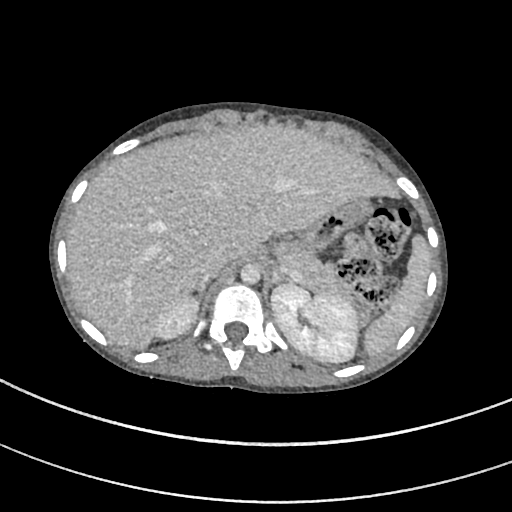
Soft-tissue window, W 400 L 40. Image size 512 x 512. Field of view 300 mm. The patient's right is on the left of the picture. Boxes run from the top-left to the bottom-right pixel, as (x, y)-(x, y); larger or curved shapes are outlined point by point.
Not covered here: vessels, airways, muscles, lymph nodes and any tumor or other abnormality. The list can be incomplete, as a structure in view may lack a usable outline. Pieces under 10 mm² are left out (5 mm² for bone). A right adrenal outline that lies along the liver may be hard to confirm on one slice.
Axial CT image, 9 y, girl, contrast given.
Outlined structures:
- Liver: outline (248, 124) (294, 128) (341, 143) (370, 160) (393, 181) (401, 194) (396, 197) (358, 194) (339, 203) (303, 230) (280, 229) (274, 232) (247, 255) (211, 272) (193, 289) (165, 299) (152, 316) (151, 336) (146, 344) (135, 348) (118, 345) (85, 314) (69, 280) (70, 224) (88, 187) (111, 162) (140, 148) (183, 134)
- Right kidney: (153, 296)-(199, 339)
- Right adrenal gland: outline (217, 273) (219, 273) (219, 276) (202, 308) (201, 301) (198, 296) (199, 289) (202, 283) (207, 278)
- Spinal canal: (225, 322)-(247, 339)
- Left kidney: outline (283, 283) (300, 286) (315, 295) (338, 296) (355, 310) (359, 331) (355, 354) (351, 359) (340, 363) (314, 359) (298, 351) (286, 339) (276, 324) (271, 308) (272, 291)
- Pancreas: outline (285, 242) (294, 243) (326, 266) (331, 267) (333, 277) (367, 310) (370, 319) (364, 327) (361, 327) (360, 314) (352, 302) (342, 295) (331, 291) (311, 290) (298, 271) (283, 263) (278, 258) (276, 249) (278, 245)
- Stomach: outline (360, 196) (366, 199) (368, 205) (364, 219) (356, 227) (345, 232) (326, 247) (319, 250) (311, 250) (302, 246) (293, 238) (295, 234) (305, 232) (312, 228) (338, 207)
- Large intestine: outline (382, 205) (407, 207) (412, 218) (412, 229) (400, 256) (385, 269) (399, 278) (399, 289) (389, 306) (375, 316) (338, 279) (334, 268) (343, 254) (345, 236) (349, 232) (361, 233) (372, 210)
- Spleen: outline (416, 235) (421, 236) (427, 242) (432, 257) (432, 265) (419, 313) (387, 351) (368, 354) (364, 350) (366, 330) (374, 320) (390, 309) (404, 286) (413, 247) (412, 240)
- Bones: (57, 241)-(66, 271); (72, 181)-(87, 202); (81, 320)-(106, 344); (113, 140)-(138, 154); (135, 353)-(157, 362); (194, 322)-(203, 335); outline (232, 286) (245, 286) (254, 292) (261, 307) (263, 318) (261, 326) (263, 331) (266, 331) (266, 326) (270, 322) (286, 345) (285, 349) (271, 340) (271, 347) (265, 352) (259, 351) (256, 345) (246, 345) (243, 340) (248, 334) (248, 326) (238, 319) (224, 324) (223, 330) (226, 335) (224, 341) (219, 342) (210, 335) (216, 300) (223, 290); (223, 348)-(243, 369); (335, 365)-(363, 376); (397, 178)-(418, 198); (397, 327)-(414, 349); (427, 228)-(437, 246); (427, 273)-(436, 295)
- Skin surface: outline (213, 102) (254, 102) (348, 116) (381, 134) (414, 170) (441, 223) (447, 255) (447, 285) (441, 310) (432, 328) (417, 348) (396, 366) (356, 387) (326, 393) (257, 393) (243, 389) (195, 387) (127, 371) (96, 352) (74, 329) (58, 298) (49, 258) (52, 223) (67, 188) (96, 155) (136, 125) (169, 110)